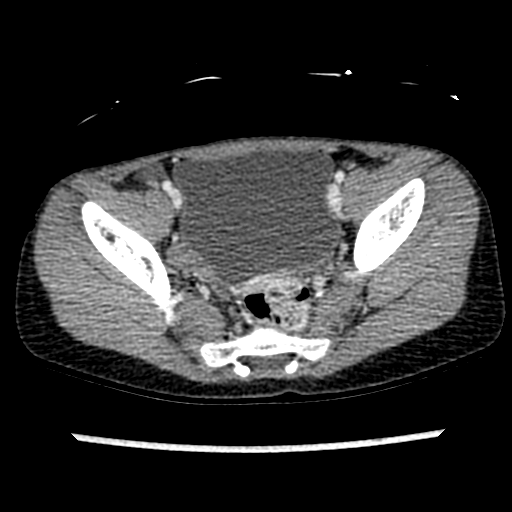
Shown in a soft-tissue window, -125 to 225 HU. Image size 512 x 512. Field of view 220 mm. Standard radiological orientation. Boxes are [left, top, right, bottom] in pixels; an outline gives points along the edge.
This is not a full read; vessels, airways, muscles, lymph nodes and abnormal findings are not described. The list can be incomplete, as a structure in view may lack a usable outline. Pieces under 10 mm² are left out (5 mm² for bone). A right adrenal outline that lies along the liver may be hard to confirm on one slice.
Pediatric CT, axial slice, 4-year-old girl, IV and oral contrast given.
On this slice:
| Organ or tissue | Where |
|---|---|
| Urinary bladder | outline 296,151 322,151 331,158 333,173 327,187 327,201 339,226 334,247 326,256 305,265 266,271 242,282 223,278 182,237 183,194 174,181 174,167 183,161 210,162 257,153 |
| Large intestine | outline 282,270 306,276 313,288 313,315 309,327 304,331 288,333 277,328 258,329 244,319 236,304 238,291 249,280 262,274 |
| Bones | outline 87,202 95,203 151,244 168,278 169,290 166,303 162,304 152,297 97,249 88,235 82,218 82,208; outline 255,330 274,330 291,337 307,340 326,339 329,342 324,353 313,360 296,351 265,355 238,355 235,360 249,369 249,373 245,376 236,373 233,362 212,366 206,362 202,355 200,350 205,344 216,345 232,342 250,335; [287, 362, 296, 371]; outline 416,178 422,181 424,188 423,204 416,224 407,237 378,266 359,273 354,261 354,247 362,222 380,204 |
| Skin surface | outline 266,135 410,142 441,150 458,160 479,185 495,233 506,306 492,341 481,350 451,363 366,389 315,396 241,400 193,399 135,389 50,363 29,350 16,323 18,263 38,207 58,181 83,168 153,152 227,138 |